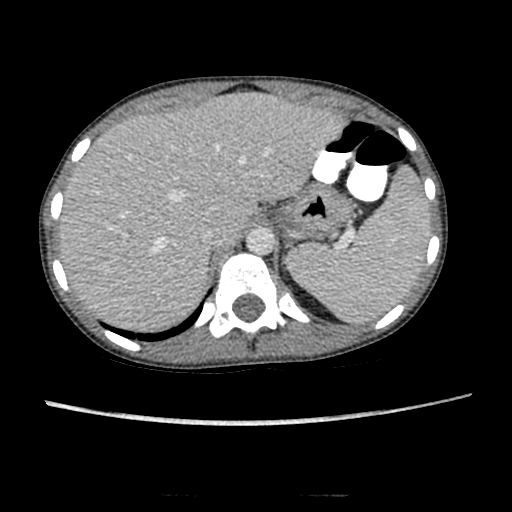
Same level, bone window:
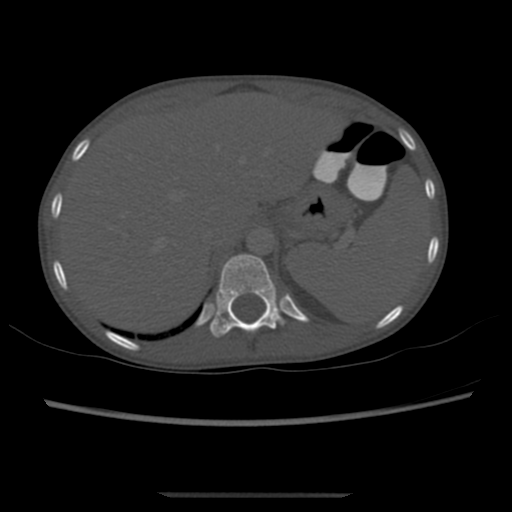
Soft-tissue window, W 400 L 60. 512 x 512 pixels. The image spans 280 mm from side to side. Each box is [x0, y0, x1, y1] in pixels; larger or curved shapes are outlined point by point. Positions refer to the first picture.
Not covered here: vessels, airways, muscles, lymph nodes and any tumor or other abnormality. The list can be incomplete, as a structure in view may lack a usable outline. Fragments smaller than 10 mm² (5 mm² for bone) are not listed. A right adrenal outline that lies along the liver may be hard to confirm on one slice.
Axial CT image, 8 y, boy, with intravenous and oral contrast.
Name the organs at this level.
Spinal canal, right lung, liver, spleen, stomach and large intestine.
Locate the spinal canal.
Outline 244,296 254,296 262,301 265,306 263,311 254,320 250,322 245,322 240,319 232,306 237,299.
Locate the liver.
Outline 244,92 322,106 347,116 349,123 339,137 323,146 298,188 284,198 258,204 252,223 222,257 202,297 182,320 157,332 136,331 106,322 73,285 60,251 60,217 68,183 76,166 99,137 128,119 223,94.
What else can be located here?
- Right lung: outline 194,314 196,315 194,321 182,331 161,338 149,337 177,328
- Spleen: outline 401,164 408,164 415,171 428,199 422,260 410,288 392,305 365,319 343,319 292,277 284,265 283,254 294,246 310,244 346,249 356,231 388,196 394,174
- Stomach: outline 312,183 324,184 341,192 352,203 354,213 344,226 333,233 322,237 306,238 292,234 279,217 277,209 301,188
- Large intestine: outline 353,121 380,126 407,149 402,159 388,165 384,192 374,201 361,201 349,193 346,180 351,166 348,164 331,183 319,181 313,176 314,167 325,147 338,140
- Bones: [51, 193, 62, 218]; [53, 260, 67, 289]; [71, 138, 89, 161]; [105, 331, 139, 350]; outline 239,254 260,258 275,286 275,302 277,303 286,293 289,294 307,317 307,321 301,322 281,310 279,314 284,322 283,324 277,322 274,328 263,325 256,330 247,331 234,326 218,337 209,329 213,315 201,325 197,325 204,305 206,303 216,305 215,298 222,266 232,256 with a hole 247,291 258,295 266,306 263,313 251,323 239,319 231,308 232,302; [376, 305, 403, 328]; [398, 128, 416, 150]; [424, 178, 435, 199]; [427, 236, 439, 264]
- Skin surface: outline 233,75 291,76 336,83 368,96 402,119 425,146 443,185 447,209 447,244 443,264 429,295 403,326 354,351 301,363 242,365 185,372 143,367 95,344 56,301 46,281 40,257 38,220 42,198 72,141 117,101 160,82